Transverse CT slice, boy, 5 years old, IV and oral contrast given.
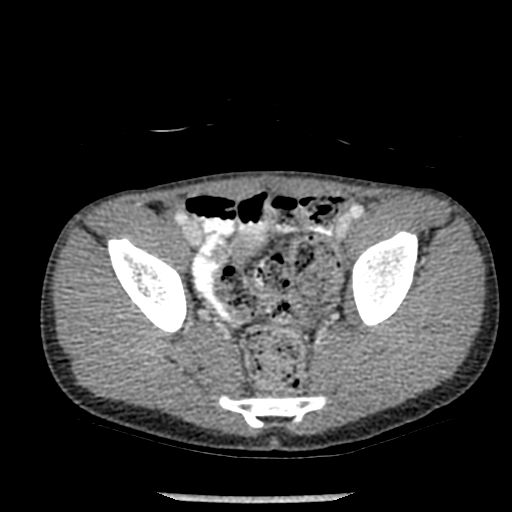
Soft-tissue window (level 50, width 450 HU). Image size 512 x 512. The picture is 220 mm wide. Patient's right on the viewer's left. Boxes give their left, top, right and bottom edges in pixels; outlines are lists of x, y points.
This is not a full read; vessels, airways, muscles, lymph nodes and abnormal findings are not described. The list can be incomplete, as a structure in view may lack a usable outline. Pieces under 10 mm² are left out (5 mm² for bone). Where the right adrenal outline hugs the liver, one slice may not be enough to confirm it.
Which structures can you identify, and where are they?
| Organ or tissue | Where |
|---|---|
| Small intestine | outline (256, 190) (265, 190) (268, 194) (267, 228) (261, 246) (246, 257) (223, 257) (216, 265) (211, 279) (211, 292) (229, 312) (230, 325) (202, 300) (194, 286) (192, 265) (204, 232) (191, 216) (176, 208) (175, 201) (192, 194) (241, 195) |
| Large intestine | outline (279, 192) (296, 195) (343, 192) (353, 196) (333, 225) (344, 264) (339, 300) (331, 314) (311, 333) (274, 320) (237, 324) (232, 319) (231, 310) (212, 286) (223, 260) (250, 259) (264, 248) (270, 225) (270, 197) |
| Rectum | outline (257, 323) (282, 324) (296, 330) (304, 338) (307, 347) (307, 367) (303, 386) (299, 391) (291, 394) (259, 394) (253, 389) (244, 365) (240, 337) (246, 327) |
| Bones | outline (123, 238) (161, 260) (179, 276) (184, 290) (186, 312) (180, 327) (175, 331) (167, 332) (156, 326) (139, 310) (118, 279) (112, 265) (108, 242); outline (222, 396) (225, 396) (230, 400) (269, 397) (281, 399) (309, 398) (322, 396) (325, 399) (325, 402) (319, 409) (307, 411) (299, 421) (295, 420) (295, 415) (256, 415) (255, 418) (260, 421) (262, 425) (260, 427) (253, 427) (245, 420) (240, 412) (223, 408) (219, 403); outline (401, 231) (414, 235) (417, 240) (410, 286) (392, 314) (375, 325) (368, 325) (361, 318) (353, 295) (354, 265) (365, 251) |
| Skin surface | outline (239, 171) (303, 171) (419, 186) (441, 192) (459, 203) (475, 219) (487, 239) (499, 293) (494, 344) (474, 383) (447, 405) (392, 431) (348, 445) (289, 453) (189, 445) (111, 423) (76, 405) (52, 376) (40, 335) (44, 273) (63, 227) (87, 204) (116, 192) |